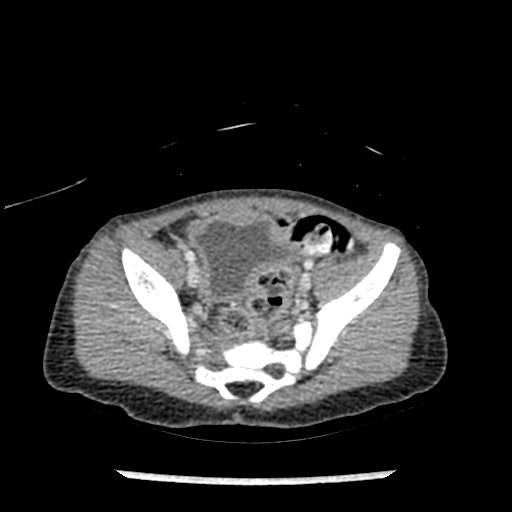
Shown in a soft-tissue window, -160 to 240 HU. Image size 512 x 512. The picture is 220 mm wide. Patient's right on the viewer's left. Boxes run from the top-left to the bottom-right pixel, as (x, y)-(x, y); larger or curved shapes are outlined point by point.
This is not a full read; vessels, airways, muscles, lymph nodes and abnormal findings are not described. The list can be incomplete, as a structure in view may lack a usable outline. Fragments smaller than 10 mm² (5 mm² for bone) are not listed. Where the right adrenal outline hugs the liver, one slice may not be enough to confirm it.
Transverse CT slice, male, younger than 2 years, contrast-enhanced.
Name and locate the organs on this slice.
Large intestine: (175, 223)-(183, 233); outline (279, 265) (297, 265) (301, 269) (293, 287) (288, 313) (285, 316) (274, 318) (269, 329) (261, 338) (244, 340) (222, 337) (219, 333) (219, 319) (223, 310) (244, 303) (254, 290) (254, 278); outline (274, 212) (284, 213) (292, 220) (307, 215) (322, 214) (329, 216) (343, 224) (351, 232) (355, 239) (355, 246) (351, 252) (342, 255) (306, 257) (300, 254) (290, 241) (279, 235). Urinary bladder: outline (244, 212) (268, 216) (274, 223) (277, 236) (293, 248) (297, 258) (257, 273) (251, 280) (250, 293) (241, 299) (205, 301) (201, 297) (203, 263) (190, 243) (188, 225) (208, 216). Bones at outline (125, 249) (137, 255) (155, 270) (176, 293) (181, 312) (187, 324) (186, 351) (182, 351) (174, 343) (173, 339) (166, 333) (168, 327) (143, 307) (134, 295) (122, 261) (122, 253); outline (388, 243) (394, 244) (400, 251) (387, 283) (378, 296) (342, 328) (315, 367) (307, 369) (305, 366) (312, 345) (310, 340) (304, 349) (296, 351) (301, 365) (298, 371) (288, 373) (294, 381) (257, 402) (251, 398) (265, 386) (260, 380) (227, 381) (224, 387) (232, 398) (225, 398) (216, 387) (198, 380) (197, 372) (202, 367) (213, 371) (231, 368) (224, 352) (236, 346) (258, 342) (273, 352) (294, 350) (294, 328) (302, 322) (309, 323) (312, 340) (317, 331) (317, 314) (322, 306) (360, 282) (377, 263) with a hole (273, 361) (282, 362) (289, 372) (280, 380) (274, 380) (259, 370). Skin surface: outline (238, 188) (302, 192) (386, 224) (402, 234) (424, 265) (431, 299) (445, 335) (446, 361) (439, 379) (426, 391) (404, 401) (294, 430) (150, 426) (112, 407) (56, 388) (44, 370) (46, 337) (66, 273) (90, 238) (108, 221) (123, 214) (195, 194).